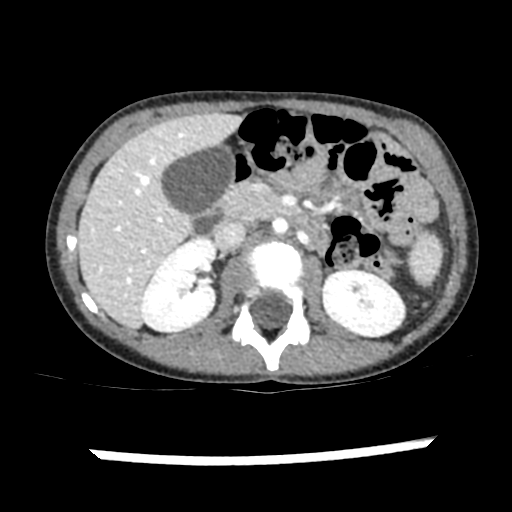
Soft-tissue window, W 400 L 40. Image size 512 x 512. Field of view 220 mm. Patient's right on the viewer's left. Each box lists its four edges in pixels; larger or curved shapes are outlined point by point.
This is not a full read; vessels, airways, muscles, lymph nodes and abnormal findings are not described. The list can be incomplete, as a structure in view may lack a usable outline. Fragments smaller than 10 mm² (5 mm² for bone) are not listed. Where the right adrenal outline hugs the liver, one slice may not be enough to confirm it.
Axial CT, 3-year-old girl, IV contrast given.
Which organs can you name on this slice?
Liver, right kidney, gallbladder, duodenum, pancreas, large intestine, spinal canal, small intestine, left kidney and spleen.
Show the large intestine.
Outline (263, 106) (282, 107) (295, 113) (315, 112) (351, 117) (365, 124) (369, 133) (350, 145) (343, 141) (320, 145) (312, 158) (283, 171) (263, 172) (256, 168) (247, 148) (236, 134) (246, 114); outline (342, 213) (355, 216) (365, 229) (379, 233) (383, 241) (381, 252) (394, 270) (394, 274) (390, 279) (365, 268) (329, 268) (325, 265) (322, 257) (329, 240) (330, 221) (334, 216).
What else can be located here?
Liver: outline (203, 114) (230, 114) (240, 116) (241, 120) (219, 141) (185, 151) (161, 168) (158, 175) (160, 195) (174, 212) (187, 220) (188, 232) (147, 280) (139, 303) (140, 325) (126, 326) (102, 308) (84, 279) (78, 251) (78, 230) (84, 205) (102, 168) (124, 144) (165, 122)
Right kidney: outline (204, 238) (213, 243) (215, 254) (209, 263) (191, 272) (189, 290) (192, 292) (200, 286) (210, 286) (215, 293) (210, 311) (192, 325) (178, 331) (153, 328) (143, 319) (141, 313) (143, 295) (150, 279) (161, 263) (178, 247) (190, 240)
Gallbladder: outline (210, 145) (222, 145) (229, 151) (232, 160) (231, 181) (223, 195) (210, 207) (194, 216) (182, 215) (162, 195) (160, 174) (163, 168) (175, 158)
Duodenum: left=190, top=202, right=228, bottom=237; left=232, top=151, right=253, bottom=186; left=289, top=211, right=318, bottom=233
Pancreas: left=224, top=182, right=287, bottom=220
Spinal canal: left=253, top=293, right=289, bottom=327
Small intestine: outline (374, 132) (389, 136) (415, 159) (419, 173) (431, 184) (438, 201) (437, 216) (408, 245) (391, 243) (385, 233) (371, 225) (362, 209) (347, 203) (336, 190) (314, 193) (278, 186) (268, 178) (313, 160) (323, 146) (338, 143) (352, 146); left=312, top=228, right=327, bottom=253; left=384, top=245, right=400, bottom=265
Left kidney: outline (342, 270) (373, 274) (398, 293) (404, 304) (404, 316) (394, 330) (382, 335) (365, 336) (345, 328) (331, 317) (324, 306) (323, 287) (330, 275)
Spleen: left=408, top=232, right=442, bottom=286
Bones: left=67, top=236, right=76, bottom=250; left=82, top=293, right=97, bottom=312; outline (273, 243) (291, 247) (301, 263) (301, 273) (294, 283) (302, 292) (302, 314) (308, 326) (309, 337) (304, 344) (289, 343) (279, 356) (277, 369) (270, 370) (262, 355) (252, 345) (248, 343) (242, 345) (240, 340) (235, 340) (232, 332) (244, 305) (247, 306) (253, 328) (268, 345) (287, 329) (293, 312) (293, 300) (281, 289) (260, 285) (254, 272) (256, 250)
Skin surface: outline (196, 90) (342, 95) (388, 104) (426, 122) (455, 160) (467, 186) (477, 223) (475, 278) (463, 308) (450, 327) (406, 363) (368, 379) (334, 387) (180, 381) (126, 363) (91, 340) (64, 308) (48, 270) (45, 236) (56, 188) (81, 145) (111, 115) (145, 98)